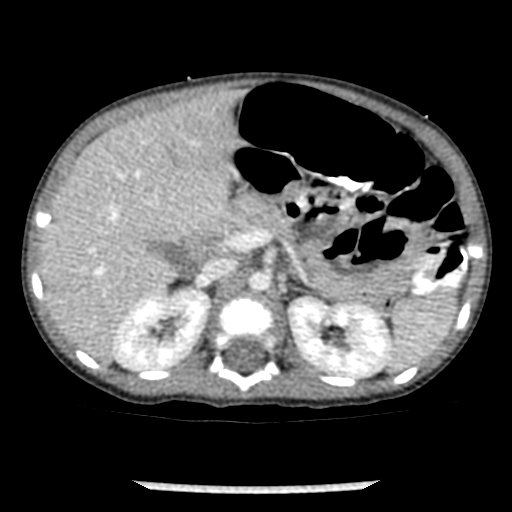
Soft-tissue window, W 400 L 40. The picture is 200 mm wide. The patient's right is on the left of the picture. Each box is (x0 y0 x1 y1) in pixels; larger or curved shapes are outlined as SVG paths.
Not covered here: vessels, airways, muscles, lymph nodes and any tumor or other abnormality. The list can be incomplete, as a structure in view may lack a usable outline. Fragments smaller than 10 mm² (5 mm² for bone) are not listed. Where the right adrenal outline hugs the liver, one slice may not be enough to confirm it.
Axial CT image, male under 2 years old, with intravenous and oral contrast.
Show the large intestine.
Outline M276 80L316 86L387 119L413 137L422 148L426 163L420 178L398 194L388 196L374 188L345 187L300 167L282 153L247 142L234 124L236 104L252 88Z; outline M453 241L459 242L465 248L468 256V269L463 283L459 286L444 285L421 294L413 292L411 288L413 275L427 269L438 257L443 246Z; 23.8 cm².
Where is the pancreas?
Outline M267 212H272L279 215L290 225L297 239L299 247L298 256L281 236L268 229L262 227H253L243 233L238 234L232 232L229 228L230 222L235 218Z; 1.8 cm².
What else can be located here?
- Spinal canal: (227 341 263 371)
- Liver: outline M230 89L245 91L234 101L230 111L236 137L227 153L230 186L223 213L214 226L188 237L175 238L163 234L145 237L143 245L149 256L174 279L150 286L132 302L111 334V362L102 363L74 344L61 330L48 305L42 280V245L66 177L81 152L110 129L186 99Z; 46.1 cm²
- Gallbladder: (147 237 199 279); 2.1 cm²
- Spleen: outline M449 289L455 290L457 306L453 321L441 342L421 360L398 371H388L386 366L392 356L393 348L392 312L396 303L403 298L424 296Z; 5.9 cm²
- Stomach: (233 194 272 214); 1.0 cm²
- Small intestine: outline M239 146L283 156L304 172L342 188L373 190L389 198L415 186L428 164L441 166L453 181L466 221L465 238L443 242L429 264L409 276L408 291L395 299L386 316L363 299H331L308 276L297 230L279 211L277 202L247 188L235 176L231 156Z; 29.7 cm²
- Right kidney: outline M159 285L165 286L169 295L188 287L206 293L210 309L203 330L190 351L174 365L156 370L125 368L115 361L112 354L116 330L131 307Z; 9.4 cm²
- Left kidney: outline M304 295L315 296L329 306L340 301H357L376 311L391 337L390 352L382 368L367 377L350 378L330 375L310 365L296 346L287 313L289 303Z; 10.2 cm²
- Bones: (32 273 42 298); (36 212 50 227); (76 351 98 368); (140 370 168 379); outline M218 356L225 369L235 372L243 378H246L263 370L270 362L274 364L278 371L275 374L273 373L268 380H260L250 385L245 390H243L230 379L221 377L216 371L214 372L210 369L214 360Z; outline M240 298H248L261 304L270 313V325L259 334L247 332L231 335L224 343L219 345L216 340L218 336H224L226 334V331L221 323L220 315L225 306L233 300Z; (322 376 354 386); (394 367 416 383); (457 303 469 328); (468 246 482 257)
- Skin surface: outline M223 73H250L288 82H336L381 94L432 121L463 155L481 193L489 223L492 245L489 284L479 318L465 344L435 377L420 388L389 401L340 409L214 408L187 403L140 405L113 397L88 384L64 366L43 341L23 292L21 249L32 196L54 153L85 119L120 98L179 80Z